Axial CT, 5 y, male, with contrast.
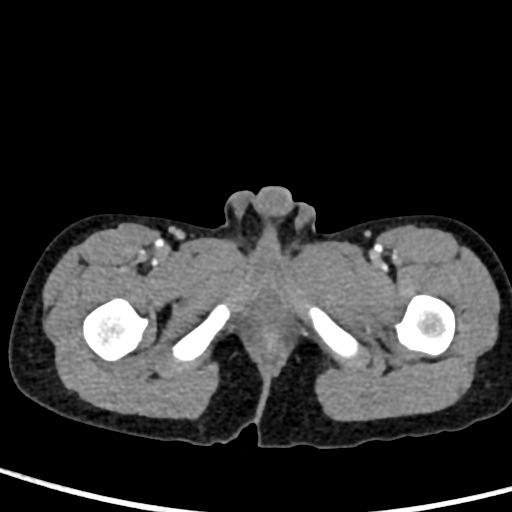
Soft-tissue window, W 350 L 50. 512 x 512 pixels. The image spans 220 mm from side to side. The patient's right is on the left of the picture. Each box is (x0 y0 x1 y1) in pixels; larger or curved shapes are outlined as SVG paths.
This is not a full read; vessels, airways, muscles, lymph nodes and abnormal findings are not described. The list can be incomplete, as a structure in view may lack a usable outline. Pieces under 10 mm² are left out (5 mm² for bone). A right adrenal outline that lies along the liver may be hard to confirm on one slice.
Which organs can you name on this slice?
Rectum, gonad, upper right femur and upper left femur.
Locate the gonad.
At (232 192 250 211).
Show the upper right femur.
Outline M115 299H122L127 302L136 314L146 321V324L134 348L118 358L106 359L98 354L87 342L83 332V325L85 319L93 311Z.
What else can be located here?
Rectum: (264 330 275 343)
Upper left femur: outline M416 296H428L438 299L444 302L453 314V335L447 347L440 353L433 354L410 348L401 343L398 338L395 327L403 320L409 303Z
Remaining bones: outline M220 305H224L227 308L229 315L222 326L214 334L204 350L194 358L189 360H183L176 357L173 350L174 346L203 323Z; outline M312 308H317L323 312L339 328L354 339L356 343V350L354 353L348 356L342 355L335 351L324 340L315 328L310 314V310Z
Body surface (skin): outline M265 187L289 192L302 201L324 226L332 229L379 218L423 214L452 218L477 232L510 271V409L448 433L341 449H275L247 436L218 445H193L99 429L57 415L33 402L20 390L12 376L8 357L14 314L34 265L62 230L83 218L108 213L209 224L221 215L235 195Z